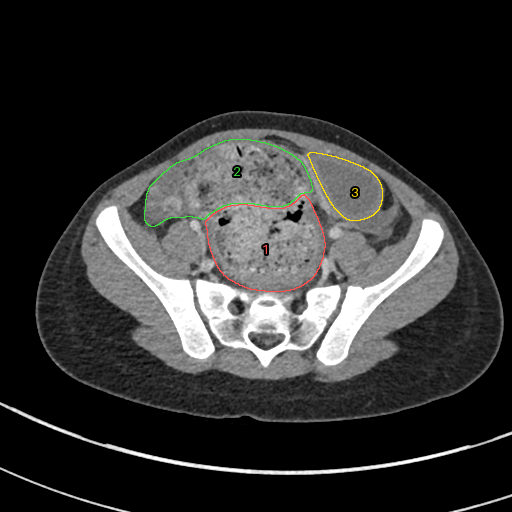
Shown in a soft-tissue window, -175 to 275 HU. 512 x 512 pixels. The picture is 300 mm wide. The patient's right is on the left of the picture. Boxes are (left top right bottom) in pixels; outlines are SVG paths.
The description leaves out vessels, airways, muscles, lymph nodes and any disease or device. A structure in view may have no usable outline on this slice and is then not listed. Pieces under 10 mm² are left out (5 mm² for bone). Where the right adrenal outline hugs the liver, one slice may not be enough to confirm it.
Axial CT image, girl, 10 years old, with contrast.
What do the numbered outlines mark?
1: rectum
2: large bowel
3: bladder
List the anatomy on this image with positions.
Large bowel: outline M229 139L256 140L289 152L304 165L312 190L301 193L283 206L231 203L203 219L171 217L155 226L148 225L144 220V210L149 186L176 162Z
Bladder: outline M309 152L336 156L370 170L377 177L382 188L379 209L373 215L360 220H349L343 217L326 196L307 155Z
Rectum: outline M303 194L313 207L325 242L323 258L314 276L294 289L265 291L244 287L223 275L210 251L205 221L226 206L247 204L283 208Z
Bone: outline M110 206H115L117 209L125 236L135 252L150 268L164 277L189 281L194 307L214 348L207 357L196 358L184 350L180 335L159 298L105 241L96 219Z; outline M197 280L220 283L243 292L248 297L246 301L237 294L227 304L228 311L234 317L225 319L217 329L221 338L227 342L244 341L242 332L248 324L246 320L252 302L268 294L277 298L288 312L282 317L287 323L288 342L300 347L306 346L316 328L311 322L298 317L308 307L307 293L311 289L328 286H338L340 293L335 308L325 319L323 329L308 347L284 349L264 366L250 349L226 345L213 332L209 319L198 301Z with a hole M263 322L273 323L276 326L275 331L285 335V339L279 345L269 350L257 348L247 337L250 331H258L257 326Z; outline M425 219L437 222L443 232L439 247L433 256L418 272L374 308L356 332L347 355L341 361L331 365L323 363L317 357V353L340 313L348 287L358 286L363 289L376 285L393 274L410 255Z
Body surface (skin): outline M240 110L309 116L345 128L385 152L450 207L489 268L503 312L499 348L477 379L448 397L375 419L279 425L246 418L199 419L133 405L85 387L56 365L38 334L36 294L46 261L77 211L106 180L181 131L212 116Z